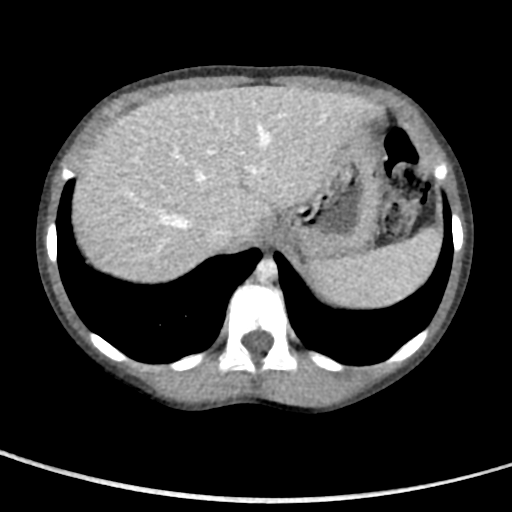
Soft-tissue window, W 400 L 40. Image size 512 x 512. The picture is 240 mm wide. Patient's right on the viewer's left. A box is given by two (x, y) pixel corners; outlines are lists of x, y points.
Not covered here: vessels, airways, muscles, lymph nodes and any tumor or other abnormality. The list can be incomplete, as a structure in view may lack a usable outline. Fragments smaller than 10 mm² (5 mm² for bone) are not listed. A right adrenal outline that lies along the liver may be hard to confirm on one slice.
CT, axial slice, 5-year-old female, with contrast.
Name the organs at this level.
Right lung, liver, vertebral canal, left lung, stomach, spleen and large bowel.
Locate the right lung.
Outline (67, 186) (71, 188) (69, 227) (81, 261) (94, 274) (116, 282) (131, 286) (163, 286) (183, 278) (211, 258) (254, 249) (259, 251) (259, 258) (251, 270) (231, 290) (221, 324) (206, 347) (170, 361) (143, 361) (131, 357) (84, 322) (64, 286) (58, 266) (56, 222).
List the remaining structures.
Liver: outline (242, 86) (283, 86) (357, 94) (380, 103) (385, 108) (385, 116) (378, 122) (355, 128) (340, 146) (315, 189) (307, 197) (270, 214) (254, 238) (245, 245) (212, 253) (183, 273) (155, 282) (128, 279) (93, 266) (78, 240) (74, 195) (81, 163) (98, 136) (123, 115) (158, 98) (188, 91)
Vertebral canal: (242, 330)-(272, 356)
Left lung: outline (445, 207) (451, 219) (451, 264) (439, 302) (422, 329) (390, 355) (370, 363) (340, 361) (320, 351) (314, 343) (304, 340) (296, 332) (288, 314) (276, 253) (285, 259) (313, 299) (322, 306) (337, 312) (385, 310) (423, 288) (434, 273) (444, 245)
Stomach: outline (366, 126) (372, 129) (377, 145) (379, 217) (371, 241) (363, 251) (349, 255) (328, 256) (308, 251) (290, 236) (281, 219) (318, 191) (347, 141)
Spleen: outline (434, 224) (440, 227) (440, 244) (429, 273) (419, 285) (393, 302) (373, 306) (344, 305) (326, 296) (308, 274) (306, 261) (309, 258) (353, 258) (401, 242)
Large bowel: outline (392, 123) (405, 127) (416, 142) (430, 177) (432, 193) (429, 203) (410, 232) (403, 237) (389, 240) (381, 231) (380, 154) (383, 134)
Bone: (47, 224)-(56, 260); (63, 169)-(73, 178); (91, 334)-(125, 360); (172, 355)-(201, 370); outline (247, 285) (262, 286) (279, 293) (286, 319) (285, 341) (288, 353) (296, 362) (294, 369) (263, 368) (264, 359) (274, 344) (274, 337) (260, 325) (245, 332) (240, 338) (240, 343) (246, 350) (254, 370) (220, 368) (220, 358) (227, 350) (232, 299) (239, 289); (312, 355)-(341, 370); outline (423, 332) (425, 332) (426, 334) (423, 341) (411, 354) (400, 360) (389, 360) (406, 344); (435, 165)-(446, 178); (452, 215)-(462, 249)
Body surface (skin): outline (206, 65) (316, 65) (373, 76) (400, 89) (423, 108) (459, 163) (471, 207) (472, 250) (467, 279) (457, 307) (433, 349) (417, 366) (361, 401) (311, 414) (256, 405) (194, 411) (169, 407) (131, 389) (91, 361) (70, 336) (50, 301) (38, 263) (36, 229) (44, 182) (60, 146) (86, 112) (118, 88) (162, 72)